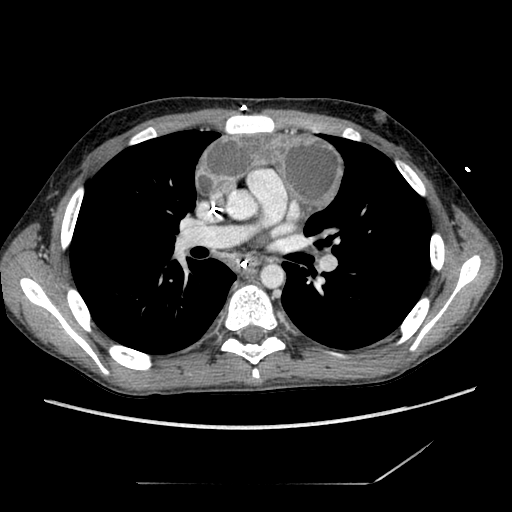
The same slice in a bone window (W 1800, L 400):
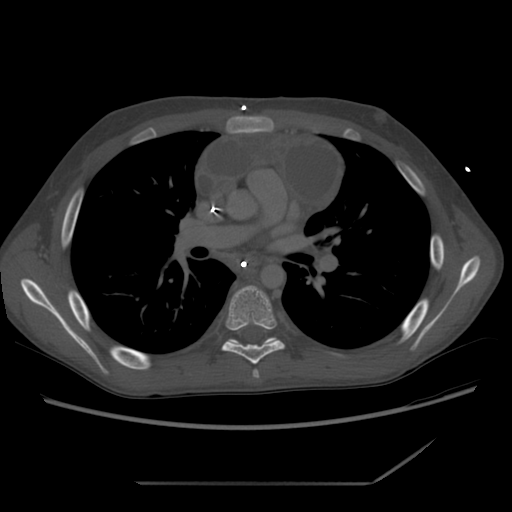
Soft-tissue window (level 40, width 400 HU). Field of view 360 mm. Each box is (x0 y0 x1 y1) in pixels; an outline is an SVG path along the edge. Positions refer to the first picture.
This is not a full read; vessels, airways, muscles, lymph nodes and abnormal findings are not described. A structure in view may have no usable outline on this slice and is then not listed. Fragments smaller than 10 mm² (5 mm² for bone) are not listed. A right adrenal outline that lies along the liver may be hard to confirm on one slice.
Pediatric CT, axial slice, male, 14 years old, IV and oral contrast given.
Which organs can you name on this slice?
Spinal canal, right lung, left lung, heart, thymus and esophagus.
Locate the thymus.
Outline M254 133L312 135L329 144L342 165V176L331 199L320 207L305 205L290 191L280 168L268 161L222 179L213 190L202 194L196 186V170L204 151L223 136Z.
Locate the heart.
Outline M261 166L275 168L288 193L297 201L302 215V247L286 253H268L265 250L268 234L263 231L235 247L210 250L201 240L196 227V204L211 194L225 196L235 188L246 190L248 172Z.
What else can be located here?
- Spinal canal: (241 326 262 342)
- Right lung: outline M186 130L215 132L217 136L197 158L193 169L195 204L177 224L173 252L161 268L156 286L158 288L162 284L164 271L176 260L183 272L179 295L183 299L192 272L188 266L190 258L217 260L235 277L221 308L199 338L174 351L147 353L112 338L94 320L74 280L70 249L82 201L92 179L123 150Z; (191 246 207 257)
- Left lung: outline M334 136L366 144L386 156L425 205L431 227L429 271L417 300L401 322L386 335L350 349L331 347L313 339L290 318L282 304V292L288 277L284 262L304 268L308 273L305 284L311 285L321 297L326 285L324 274L333 272L340 265L333 253V247L342 240L338 225L325 227L312 235L304 231L308 219L333 202L342 184L346 164L342 154L328 139Z with a hole M366 204L368 208L360 218L359 213Z; outline M297 252L308 254L312 257L311 272L305 263L293 261L287 257L288 255L295 254Z; outline M334 235H336L333 236L330 241H327L322 245L318 242L321 240H325L330 236L332 237Z
- Esophagus: (229 252 260 277)
- Bones: outline M23 278H28L34 281L42 289L47 298L60 313L67 324L91 348L101 365L107 371V373H104L95 360L66 332L58 319L51 312L44 307L35 304L26 296L20 285V281Z; outline M79 189L82 190V196L73 231L69 242L63 247L61 242V228L64 214L72 196Z; outline M70 290H74L77 292L87 308L89 314L88 331L79 324L70 309L67 300V295Z; (110 346 150 370); outline M148 128H153L156 134L155 136H151L135 143H131L132 139L136 135Z; outline M270 337L278 339L283 343L284 347L282 349L266 354L256 363H252L245 357L236 353L224 351L221 348L222 345L231 338L244 346L247 344H256L260 346L266 339Z; (226 115 273 133); (226 285 275 330); (252 369 259 377); (343 128 359 139); outline M397 163L403 171L405 170V165L415 173L423 184V194L419 193L408 182L398 168Z; outline M425 298L428 301V309L425 317L417 329L407 339L399 342L403 335L401 326L404 320L417 303Z; outline M473 256H478L480 260L479 268L475 277L459 289L442 314L424 334L417 346L414 349H411L410 348L424 326L436 316L450 298L457 285L461 267L467 260Z; (430 235 444 269)
- Skin surface: outline M178 96L331 98L372 106L388 114L436 158L497 240L502 258L501 273L479 312L453 342L422 364L387 383L363 387L127 397L100 387L42 350L17 328L6 310L1 296V242L59 163L96 123L128 106Z